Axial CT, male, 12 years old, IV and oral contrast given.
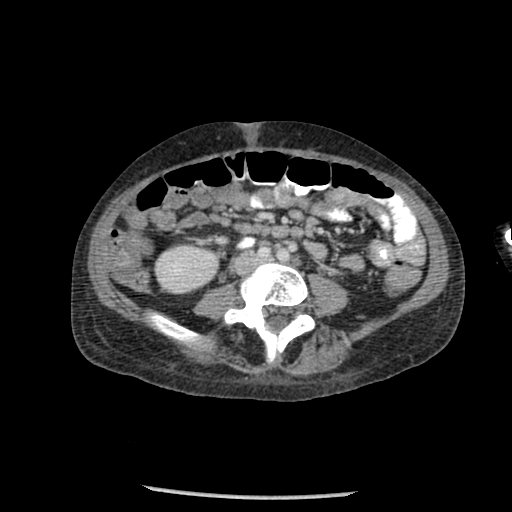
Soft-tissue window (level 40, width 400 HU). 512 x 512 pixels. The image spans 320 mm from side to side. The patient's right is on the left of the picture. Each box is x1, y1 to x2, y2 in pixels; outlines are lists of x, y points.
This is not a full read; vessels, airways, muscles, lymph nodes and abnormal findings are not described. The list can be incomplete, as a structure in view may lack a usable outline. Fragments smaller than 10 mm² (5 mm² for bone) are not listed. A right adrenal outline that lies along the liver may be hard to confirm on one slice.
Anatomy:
Large intestine: outline [113, 225, 121, 230, 132, 228, 139, 230, 154, 241, 155, 253, 153, 255, 143, 254, 140, 257, 149, 272, 147, 283, 149, 291, 135, 291, 118, 283, 110, 276, 107, 262, 107, 245, 109, 231]; outline [198, 186, 203, 187, 210, 195, 212, 199, 211, 204, 203, 207, 198, 207, 193, 203, 189, 193, 190, 190]; outline [395, 261, 404, 262, 414, 266, 420, 269, 423, 272, 423, 275, 415, 286, 399, 295, 391, 297, 386, 293, 383, 284, 384, 276, 387, 270]; 14.8 cm². Small intestine: outline [246, 150, 277, 150, 318, 156, 347, 162, 370, 172, 395, 190, 413, 213, 425, 241, 424, 264, 417, 265, 394, 257, 384, 268, 376, 265, 368, 255, 367, 241, 379, 238, 390, 243, 392, 238, 367, 210, 358, 206, 349, 209, 353, 216, 350, 222, 315, 217, 296, 207, 251, 210, 220, 204, 202, 183, 196, 183, 187, 189, 188, 202, 174, 211, 174, 220, 200, 211, 209, 220, 208, 224, 163, 231, 151, 222, 144, 229, 131, 227, 122, 217, 128, 201, 146, 182, 196, 160]; outline [247, 235, 253, 235, 257, 237, 257, 243, 245, 249, 234, 249, 234, 246]; outline [303, 239, 309, 239, 328, 244, 329, 250, 325, 257, 321, 261, 315, 259, 304, 246, 302, 241]; outline [352, 253, 360, 254, 363, 258, 365, 265, 364, 270, 357, 274, 353, 273, 349, 269, 339, 264, 339, 259, 343, 255]; 68.0 cm². The right kidney is at outline [179, 244, 211, 250, 215, 254, 217, 266, 214, 274, 205, 284, 191, 291, 176, 294, 168, 292, 160, 286, 155, 263, 163, 252]; 9.5 cm². Bones at outline [155, 315, 161, 316, 193, 332, 196, 335, 188, 339, 181, 339, 170, 335, 163, 331, 154, 321, 155, 319, 152, 317]; outline [268, 263, 295, 270, 301, 276, 307, 294, 298, 304, 263, 305, 264, 327, 277, 337, 299, 315, 306, 314, 314, 322, 312, 328, 292, 338, 281, 351, 276, 349, 271, 360, 266, 342, 254, 327, 248, 327, 241, 321, 228, 323, 224, 317, 230, 309, 239, 310, 245, 307, 246, 302, 241, 292, 242, 284, 257, 268]; x1=505 y1=230 x2=510 y2=243. The skin surface is at outline [267, 120, 308, 122, 351, 136, 397, 164, 435, 199, 457, 235, 465, 271, 463, 307, 450, 340, 423, 363, 392, 377, 350, 391, 301, 401, 195, 396, 116, 373, 91, 362, 74, 339, 70, 290, 76, 243, 98, 200, 138, 157, 179, 132, 211, 122]; outline [503, 226, 510, 226, 511, 231, 510, 268, 503, 263, 498, 255, 494, 240, 497, 230].